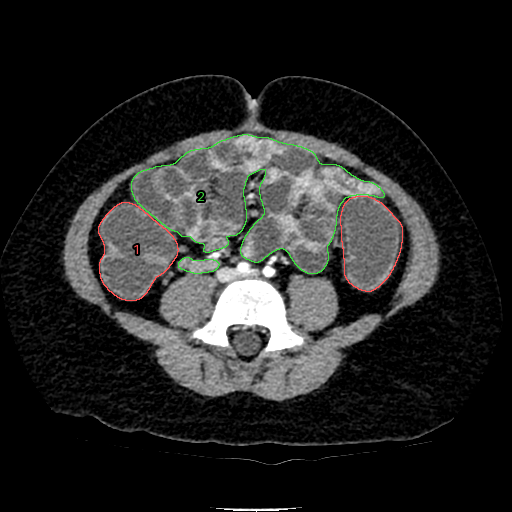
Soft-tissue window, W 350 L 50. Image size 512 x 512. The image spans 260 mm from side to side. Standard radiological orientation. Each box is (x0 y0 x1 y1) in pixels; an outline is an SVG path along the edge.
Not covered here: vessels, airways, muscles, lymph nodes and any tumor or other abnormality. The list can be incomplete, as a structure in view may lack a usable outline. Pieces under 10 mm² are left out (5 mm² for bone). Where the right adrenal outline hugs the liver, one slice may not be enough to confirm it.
Transverse CT slice, 4-year-old male, IV contrast given.
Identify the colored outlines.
1: large intestine
2: small intestine
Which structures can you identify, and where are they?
- Small intestine: outline M242 134L268 137L306 148L320 163L339 165L383 191V197L357 194L343 200L327 246L328 260L321 271L307 273L301 270L282 248L258 262L241 255L240 247L245 235L264 213L259 194L264 169L250 174L245 182L246 221L242 230L227 236L225 247L209 252L203 251L202 243L166 227L134 199L131 181L138 172L172 164L190 150L207 148Z; outline M184 257H189L193 260L213 259L216 260L219 263V265L213 271L193 273L178 267V262Z; about 51.7 cm² on this slice
- Large intestine: outline M121 202L135 204L147 213L173 236L178 248L169 267L136 300H125L114 295L103 284L99 273L104 245L98 226L105 215Z; outline M355 196H368L381 202L402 226L401 248L395 265L388 277L371 291L358 289L349 283L344 275L340 215L344 203Z; about 26.6 cm² on this slice
- Skeleton: outline M243 281L266 283L279 295L285 310L286 323L292 332L302 338L300 344L266 351L271 333L266 326L257 323L229 325L225 330L228 343L226 346L207 343L194 336L197 330L211 321L218 300L226 289L235 282Z
- Outer skin contour: outline M205 74L226 76L251 89L287 76H308L347 86L397 115L441 164L479 230L501 298V321L489 358L469 395L443 425L415 439L388 443L323 447L229 446L187 443L120 431L91 419L63 414L44 398L22 358L1 300V245L47 173L90 125L118 104L153 86Z